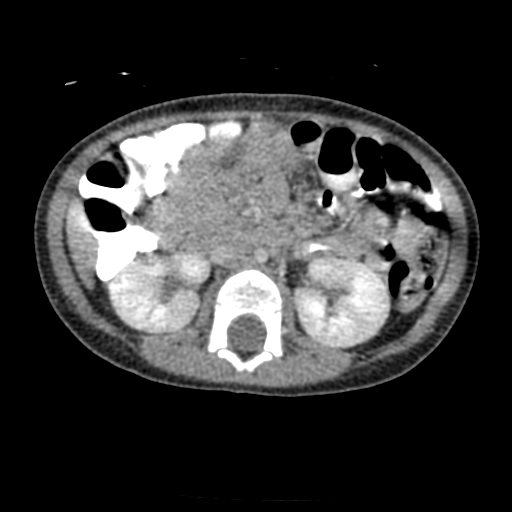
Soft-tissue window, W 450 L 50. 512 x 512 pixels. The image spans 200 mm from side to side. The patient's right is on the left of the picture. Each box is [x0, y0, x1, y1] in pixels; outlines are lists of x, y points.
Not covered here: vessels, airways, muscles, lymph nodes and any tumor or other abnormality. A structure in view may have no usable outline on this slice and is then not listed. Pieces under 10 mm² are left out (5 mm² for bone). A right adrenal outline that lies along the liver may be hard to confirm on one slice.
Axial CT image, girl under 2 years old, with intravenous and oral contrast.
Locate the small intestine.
Outline 298,120 342,124 399,145 425,168 435,184 441,205 406,190 369,194 367,199 388,219 388,227 360,258 329,253 306,257 297,250 296,234 277,222 249,229 230,223 197,225 185,234 182,246 161,248 159,234 140,219 140,207 144,202 160,197 169,178 180,174 187,150 205,142 237,139 250,129 288,125.
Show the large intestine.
Outline 223,120 241,123 241,134 203,140 187,147 181,156 178,172 165,177 164,190 139,204 137,220 157,235 158,248 138,253 109,279 100,279 96,272 99,242 86,220 78,191 78,182 85,170 96,158 127,138 180,123 209,124; [249, 120, 269, 126]; outline 395,192 411,194 442,210 449,230 447,256 439,279 426,299 407,313 395,308 384,276 366,259 370,248 386,235 392,222 377,207 376,199 382,194.
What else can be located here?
- Spinal canal: [229, 317, 263, 348]
- Liver: outline 75,192 77,193 83,219 97,243 93,280 90,289 84,283 76,268 67,240 67,213
- Duodenum: [187, 226, 294, 251]
- Right kidney: outline 177,252 199,254 210,266 207,278 191,285 199,296 199,306 192,319 180,329 166,333 142,331 125,323 110,301 108,287 112,279 135,259 169,256
- Left kidney: outline 319,257 359,262 383,281 390,308 381,328 369,339 348,347 331,347 318,343 303,329 296,313 293,292 300,286 312,286 308,265
- Bones: outline 249,269 267,276 277,287 281,298 281,355 273,354 271,359 263,361 251,371 245,368 238,370 231,362 219,357 216,350 213,352 208,350 220,289 230,277 with a hole 248,312 256,314 261,319 265,324 267,335 264,350 243,363 225,348 226,330 232,319
- Skin surface: outline 221,92 311,95 370,110 416,134 457,172 469,192 478,222 479,251 475,276 450,330 414,367 370,387 322,395 270,396 177,387 146,379 104,360 80,342 57,315 42,285 34,244 38,201 54,167 83,138 128,112 176,98